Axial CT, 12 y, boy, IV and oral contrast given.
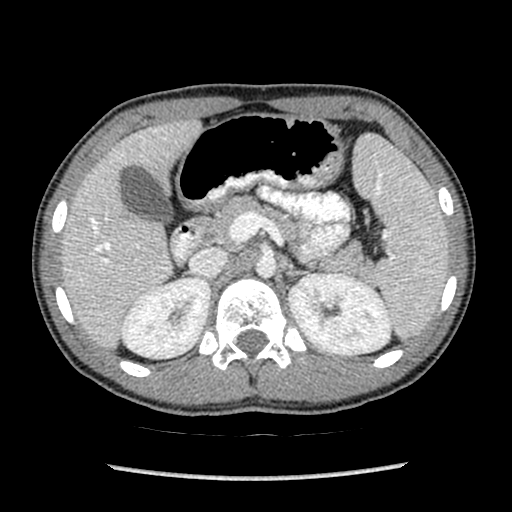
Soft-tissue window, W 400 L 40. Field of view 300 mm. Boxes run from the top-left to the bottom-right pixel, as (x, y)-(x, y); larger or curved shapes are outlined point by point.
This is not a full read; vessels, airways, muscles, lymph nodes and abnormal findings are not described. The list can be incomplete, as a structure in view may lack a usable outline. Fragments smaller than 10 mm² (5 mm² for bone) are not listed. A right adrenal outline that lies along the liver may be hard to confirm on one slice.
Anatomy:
Spinal canal: (234, 330)-(269, 354)
Liver: outline (192, 119) (199, 120) (202, 126) (172, 167) (170, 191) (140, 164) (129, 163) (119, 170) (119, 202) (128, 212) (163, 228) (173, 274) (143, 290) (131, 302) (121, 321) (117, 346) (104, 348) (86, 333) (66, 289) (62, 244) (68, 214) (87, 175) (124, 138) (151, 126)
Gallbladder: (119, 165)-(173, 223)
Spleen: outline (363, 132) (378, 134) (416, 166) (433, 191) (446, 230) (444, 286) (428, 322) (412, 338) (397, 335) (378, 281) (376, 265) (391, 253) (389, 232) (371, 202) (357, 192) (352, 181) (354, 144)
Stomach: outline (252, 112) (302, 114) (323, 118) (335, 125) (345, 137) (348, 148) (345, 169) (340, 178) (327, 188) (307, 191) (291, 191) (257, 182) (249, 190) (231, 195) (211, 215) (184, 211) (175, 190) (176, 171) (184, 153) (204, 128) (230, 116)
Pancreas: outline (246, 193) (254, 196) (261, 205) (270, 204) (275, 210) (285, 212) (289, 219) (295, 224) (297, 230) (296, 237) (292, 240) (286, 240) (277, 225) (270, 218) (258, 211) (249, 209) (235, 217) (227, 226) (227, 233) (235, 245) (234, 249) (230, 251) (226, 250) (216, 242) (204, 247) (199, 247) (198, 245) (204, 237) (216, 212) (232, 197) (236, 195) (241, 196); outline (354, 238) (359, 240) (362, 245) (363, 253) (373, 262) (378, 284) (375, 287) (365, 280) (348, 273) (336, 271) (311, 271) (305, 266) (310, 262) (317, 261) (341, 249)
Duodenum: outline (197, 216) (207, 216) (211, 219) (196, 248) (187, 258) (184, 267) (179, 268) (174, 262) (171, 254) (169, 243) (170, 238) (174, 230) (181, 223)
Small intestine: outline (263, 185) (297, 194) (326, 189) (338, 193) (349, 208) (351, 233) (348, 240) (322, 257) (304, 263) (298, 261) (288, 247) (288, 244) (299, 236) (294, 216) (289, 211) (259, 199) (256, 189)
Left adrenal gland: (285, 270)-(310, 276)
Right kidney: outline (186, 277) (203, 279) (210, 287) (207, 317) (194, 345) (186, 352) (170, 358) (150, 358) (127, 348) (121, 340) (121, 330) (136, 299) (150, 288)
Left kidney: outline (313, 273) (345, 274) (370, 286) (389, 315) (390, 340) (379, 349) (353, 355) (332, 354) (313, 345) (302, 333) (288, 304) (292, 287) (304, 276)
Bones: (52, 201)-(66, 231); outline (59, 287) (63, 290) (68, 300) (73, 318) (71, 322) (63, 316) (58, 306) (56, 299) (56, 290); (120, 361)-(149, 377); outline (244, 279) (265, 284) (277, 298) (281, 314) (286, 321) (282, 345) (290, 362) (285, 367) (280, 367) (271, 357) (257, 358) (270, 341) (266, 333) (253, 327) (242, 330) (234, 337) (232, 343) (246, 356) (232, 359) (225, 369) (216, 366) (212, 359) (219, 349) (218, 346) (208, 354) (199, 350) (207, 331) (213, 334) (217, 342) (219, 341) (216, 320) (220, 298) (229, 286); (284, 328)-(305, 351); (374, 350)-(402, 367); (438, 188)-(452, 214); (441, 276)-(456, 310)
Skin surface: outline (223, 82) (342, 84) (373, 90) (398, 105) (452, 167) (467, 198) (473, 221) (473, 286) (465, 313) (452, 339) (437, 360) (411, 384) (357, 407) (320, 415) (248, 412) (180, 416) (150, 409) (106, 390) (80, 373) (55, 343) (40, 311) (32, 277) (34, 223) (55, 171) (87, 131) (122, 102) (161, 90)